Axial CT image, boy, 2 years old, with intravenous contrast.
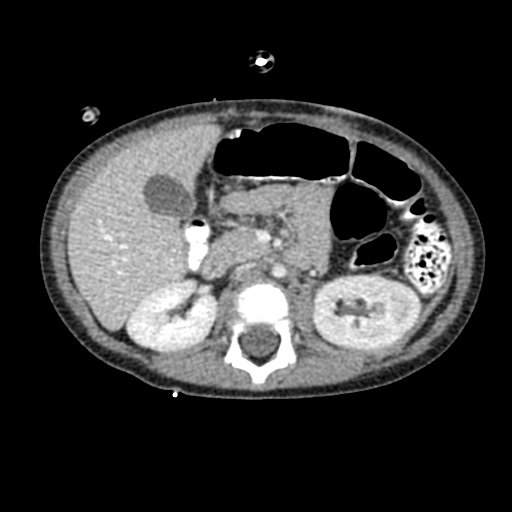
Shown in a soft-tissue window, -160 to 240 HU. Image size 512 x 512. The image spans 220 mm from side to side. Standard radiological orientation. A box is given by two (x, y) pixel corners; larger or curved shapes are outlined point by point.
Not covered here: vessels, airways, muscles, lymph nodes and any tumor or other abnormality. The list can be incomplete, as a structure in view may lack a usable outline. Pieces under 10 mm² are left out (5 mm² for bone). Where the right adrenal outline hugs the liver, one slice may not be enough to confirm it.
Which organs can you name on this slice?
Liver, right kidney, gallbladder, large intestine, duodenum, pancreas, small intestine, spinal canal and left kidney.
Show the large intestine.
Outline (196, 214) (203, 214) (206, 216) (211, 227) (212, 235) (208, 249) (201, 262) (199, 275) (192, 276) (188, 275) (186, 272) (182, 226) (186, 220); outline (280, 120) (308, 121) (362, 136) (396, 153) (423, 176) (427, 200) (439, 218) (452, 250) (447, 277) (434, 295) (422, 297) (404, 274) (402, 253) (410, 229) (399, 221) (391, 205) (386, 227) (399, 240) (397, 256) (381, 267) (353, 271) (348, 264) (358, 243) (338, 243) (328, 222) (328, 207) (335, 183) (267, 181) (228, 185) (210, 179) (206, 158) (224, 131).
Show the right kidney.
Outline (191, 278) (196, 281) (193, 293) (167, 315) (178, 314) (183, 318) (195, 298) (202, 294) (211, 294) (217, 303) (217, 309) (215, 319) (205, 337) (191, 347) (169, 352) (150, 349) (135, 342) (127, 333) (126, 321) (138, 301) (155, 288).
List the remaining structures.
Liver: outline (200, 123) (214, 123) (221, 130) (197, 172) (193, 187) (169, 172) (155, 171) (144, 178) (139, 190) (143, 206) (151, 216) (173, 220) (179, 226) (185, 274) (181, 279) (143, 293) (120, 328) (109, 331) (80, 293) (72, 275) (67, 232) (74, 205) (97, 173) (130, 144)
Gallbladder: outline (157, 173) (173, 176) (188, 188) (195, 202) (195, 207) (188, 217) (181, 219) (165, 218) (156, 216) (148, 211) (142, 197) (142, 186) (148, 177)
Duodenum: outline (263, 242) (270, 243) (271, 251) (269, 254) (260, 258) (234, 263) (230, 265) (221, 276) (214, 279) (206, 280) (202, 276) (202, 264) (209, 251) (215, 253) (233, 252) (246, 246); outline (295, 242) (303, 245) (309, 253) (311, 267) (305, 271) (296, 269) (286, 263) (282, 258) (282, 252) (284, 249)
Pancreas: outline (245, 222) (250, 223) (253, 227) (253, 231) (257, 239) (255, 243) (228, 251) (212, 250) (211, 246) (219, 236)
Small intestine: outline (273, 183) (309, 183) (333, 187) (326, 208) (332, 250) (324, 274) (319, 274) (315, 269) (307, 246) (292, 237) (284, 216) (237, 215) (218, 209) (219, 198) (226, 192)
Spinal canal: outline (257, 325) (263, 325) (270, 328) (277, 338) (277, 344) (275, 348) (267, 355) (252, 355) (248, 353) (243, 347) (243, 334) (247, 329)
Left kidney: outline (347, 275) (380, 276) (408, 286) (420, 304) (413, 326) (394, 343) (368, 351) (342, 347) (323, 338) (312, 318) (316, 295) (328, 282)
Bones: outline (256, 284) (270, 284) (278, 288) (283, 294) (287, 304) (287, 314) (282, 319) (288, 321) (290, 343) (295, 356) (292, 363) (271, 371) (261, 383) (255, 383) (247, 371) (234, 367) (230, 362) (225, 361) (234, 335) (233, 326) (239, 322) (243, 323) (243, 329) (237, 334) (236, 341) (243, 358) (261, 367) (277, 356) (282, 337) (274, 325) (265, 321) (246, 322) (238, 310) (239, 295) (246, 288)
Skin surface: outline (224, 99) (282, 99) (359, 112) (409, 136) (451, 174) (477, 214) (485, 257) (481, 287) (471, 315) (443, 353) (406, 377) (364, 391) (295, 399) (222, 399) (176, 393) (145, 383) (103, 362) (74, 337) (49, 298) (40, 264) (42, 219) (59, 176) (83, 148) (126, 123) (173, 106)